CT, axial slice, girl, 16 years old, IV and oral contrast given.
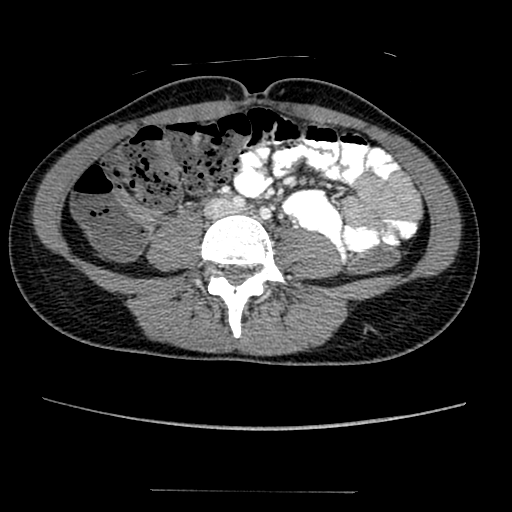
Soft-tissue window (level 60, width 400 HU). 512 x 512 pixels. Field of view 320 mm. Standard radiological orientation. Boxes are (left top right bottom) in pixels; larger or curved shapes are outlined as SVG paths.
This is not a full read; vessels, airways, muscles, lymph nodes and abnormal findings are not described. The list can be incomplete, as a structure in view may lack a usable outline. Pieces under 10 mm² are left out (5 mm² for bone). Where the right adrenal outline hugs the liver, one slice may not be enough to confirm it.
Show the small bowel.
Outline M254 107L350 130L361 134L371 145L385 150L419 192L423 212L414 234L396 245H372L344 262L329 239L301 227L284 211V197L299 189L323 192L338 210L341 200L353 193L345 183L322 174L305 159L281 178H276L257 197H244L237 193L233 182L239 155L252 135L248 111Z.
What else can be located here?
Large bowel: outline M236 110L246 114L251 130L233 162L232 175L227 183L206 195L185 193L176 207L162 212L145 247L134 261H113L92 246L74 220L70 205L71 189L87 166L144 126L202 120Z; (347 246 401 276)
Bone: outline M231 215H244L260 223L272 243L274 264L283 278V281L266 279L262 283L263 291L247 298L241 312V332L238 337L234 336L229 324L228 307L223 298L208 291L210 279L221 276L235 287L259 273L264 265L221 264L205 260L201 255V245L208 229L216 221Z
Body surface (skin): outline M203 74L226 76L251 90H261L287 78H311L341 86L407 128L448 164L463 184L475 211L479 259L467 300L438 335L398 357L362 365H272L249 361L179 359L82 343L56 330L29 305L14 279L8 234L18 196L35 168L63 141L99 118L159 86Z